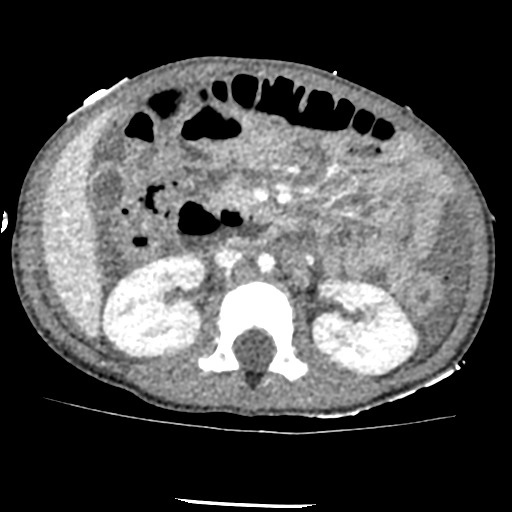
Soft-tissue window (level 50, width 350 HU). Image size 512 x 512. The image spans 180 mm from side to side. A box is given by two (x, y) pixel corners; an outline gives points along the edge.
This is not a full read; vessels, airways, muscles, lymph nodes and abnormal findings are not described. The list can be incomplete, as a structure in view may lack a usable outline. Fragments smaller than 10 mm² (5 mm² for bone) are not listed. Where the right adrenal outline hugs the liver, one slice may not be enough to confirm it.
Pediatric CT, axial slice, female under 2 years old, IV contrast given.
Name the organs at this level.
Liver, gallbladder, right kidney, large intestine, small intestine, duodenum, pancreas, spinal canal and left kidney.
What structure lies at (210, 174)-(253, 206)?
Pancreas.
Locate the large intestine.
Outline (139, 109) (148, 110) (155, 117) (162, 143) (181, 175) (184, 187) (172, 213) (173, 247) (153, 259) (128, 267) (116, 253) (111, 218) (125, 204) (130, 192) (122, 127) (127, 118); outline (251, 71) (290, 76) (345, 96) (390, 120) (397, 127) (397, 134) (390, 142) (378, 142) (348, 132) (311, 132) (226, 103) (199, 103) (193, 96) (194, 88) (208, 80) (224, 74); (407, 272)-(451, 321); about 20.3 cm² on this slice.
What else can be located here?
- Liver: outline (114, 107) (119, 110) (95, 143) (85, 186) (100, 281) (99, 329) (97, 335) (90, 338) (71, 318) (48, 275) (42, 245) (42, 211) (49, 178) (65, 148) (87, 124); about 10.9 cm² on this slice
- Gallbladder: (89, 160)-(127, 214); about 2.1 cm² on this slice
- Right kidney: outline (181, 252) (195, 254) (205, 268) (201, 284) (180, 297) (201, 314) (196, 338) (183, 351) (168, 356) (144, 358) (124, 353) (110, 341) (102, 327) (102, 314) (110, 291) (118, 280) (133, 270); about 10.1 cm² on this slice
- Small intestine: outline (188, 81) (191, 82) (191, 96) (198, 105) (222, 104) (282, 122) (309, 134) (348, 134) (383, 145) (394, 142) (399, 131) (405, 129) (443, 161) (453, 177) (455, 189) (441, 217) (433, 251) (400, 304) (382, 285) (368, 279) (340, 274) (323, 275) (305, 290) (288, 279) (274, 252) (274, 244) (296, 233) (325, 237) (335, 231) (335, 226) (327, 219) (291, 214) (285, 209) (284, 206) (294, 196) (294, 187) (289, 181) (255, 184) (239, 173) (230, 172) (206, 197) (186, 194) (186, 180) (166, 148) (156, 114) (143, 101) (161, 88); about 39.1 cm² on this slice
- Duodenum: outline (188, 196) (197, 198) (213, 209) (236, 201) (277, 210) (292, 217) (321, 220) (331, 224) (333, 229) (324, 235) (301, 230) (274, 238) (260, 248) (223, 247) (212, 255) (201, 256) (194, 251) (181, 250) (174, 234) (176, 207); about 6.9 cm² on this slice
- Spinal canal: (239, 335)-(270, 364)
- Left kidney: outline (330, 277) (375, 284) (394, 299) (418, 336) (414, 351) (402, 364) (383, 374) (365, 375) (335, 365) (317, 348) (311, 333) (315, 318) (327, 312) (351, 315) (339, 303) (318, 297) (319, 285); about 9.3 cm² on this slice
- Skeleton: outline (251, 282) (272, 286) (287, 300) (292, 313) (293, 352) (306, 367) (302, 375) (290, 379) (271, 369) (276, 344) (270, 334) (258, 326) (245, 329) (234, 339) (232, 351) (237, 362) (235, 368) (215, 371) (205, 370) (200, 366) (200, 360) (210, 356) (216, 349) (224, 299) (236, 288)
- Outer skin contour: outline (202, 56) (294, 64) (331, 74) (409, 109) (434, 129) (462, 159) (491, 213) (495, 244) (494, 276) (479, 329) (459, 364) (447, 376) (398, 400) (337, 419) (181, 413) (149, 404) (90, 376) (66, 361) (41, 337) (20, 300) (11, 259) (13, 219) (22, 184) (33, 160) (64, 120) (95, 92) (148, 70)